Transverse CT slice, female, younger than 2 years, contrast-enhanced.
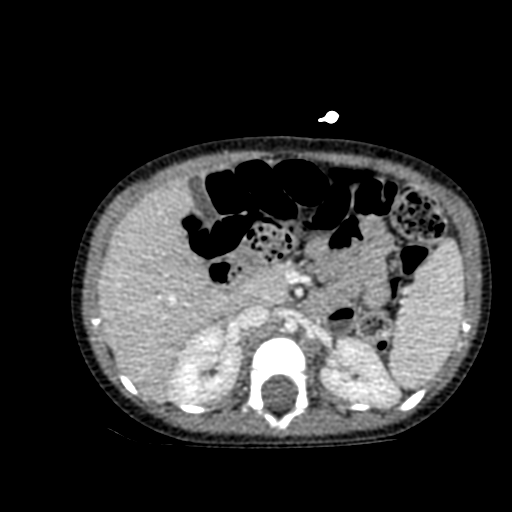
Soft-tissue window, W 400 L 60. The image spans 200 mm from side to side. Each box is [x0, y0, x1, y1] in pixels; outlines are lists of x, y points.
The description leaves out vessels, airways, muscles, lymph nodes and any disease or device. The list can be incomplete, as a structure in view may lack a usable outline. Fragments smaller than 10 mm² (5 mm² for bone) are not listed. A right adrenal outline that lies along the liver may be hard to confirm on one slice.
Anatomy:
- Liver: outline 177,178 183,178 190,205 179,219 187,247 203,264 208,283 227,295 228,307 221,315 192,331 183,341 167,373 164,400 158,403 130,381 116,364 101,314 99,281 106,247 122,219 151,190
- Right kidney: outline 209,326 219,327 223,336 235,342 241,349 241,362 235,383 226,395 215,401 186,404 170,400 167,396 168,382 180,352 194,334
- Large intestine: outline 254,158 303,158 320,165 362,170 373,178 419,184 438,197 448,219 448,231 434,243 412,276 406,278 398,268 401,243 392,225 382,217 366,218 351,211 332,230 301,231 295,238 296,244 291,253 276,263 252,259 240,247 235,255 244,265 243,272 230,287 217,285 209,279 206,263 190,249 182,218 193,213 204,221 215,222 220,214 206,189 206,174 216,168; [355, 307, 392, 352]
- Gallbladder: outline 192,174 200,174 202,177 203,186 207,197 217,213 216,218 213,220 207,220 199,216 194,210 186,184 186,179
- Duodenum: [231, 281, 250, 309]; [305, 296, 328, 318]
- Pancreas: [248, 266, 288, 304]
- Spinal canal: [262, 376, 295, 409]
- Small intestine: outline 351,214 359,219 380,219 385,223 394,238 393,247 386,256 387,272 400,276 402,286 394,305 361,307 356,312 351,331 335,336 324,326 331,306 329,301 312,292 312,288 324,284 315,277 303,250 310,237 333,232
- Left kidney: outline 343,337 361,340 376,352 388,375 401,392 401,397 393,406 381,408 364,402 350,402 334,395 321,383 319,373 322,368 337,367 340,364 336,344
- Spleen: outline 449,237 459,247 464,282 464,304 457,335 435,375 416,388 404,388 395,381 389,367 396,320 416,273 436,246
- Skeleton: [92, 318, 99, 325]; [120, 376, 137, 393]; [180, 404, 204, 413]; outline 273,338 293,341 304,357 305,366 302,373 305,376 307,405 284,428 271,425 264,415 268,414 278,422 296,409 299,393 298,386 288,375 282,373 273,374 262,383 260,394 263,404 260,413 248,404 254,354 264,342; [352, 404, 367, 409]; [401, 390, 424, 410]
- Outer skin contour: outline 250,135 348,138 407,152 449,175 467,193 479,213 492,268 492,302 483,344 453,395 428,418 391,441 329,448 189,447 145,427 124,413 100,388 82,358 71,320 70,284 82,233 99,202 122,177 152,158 200,142